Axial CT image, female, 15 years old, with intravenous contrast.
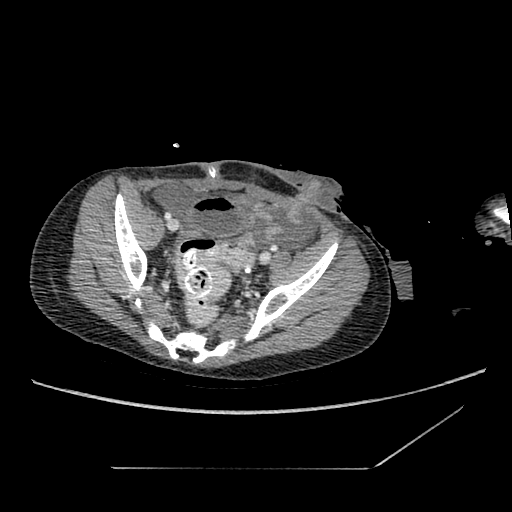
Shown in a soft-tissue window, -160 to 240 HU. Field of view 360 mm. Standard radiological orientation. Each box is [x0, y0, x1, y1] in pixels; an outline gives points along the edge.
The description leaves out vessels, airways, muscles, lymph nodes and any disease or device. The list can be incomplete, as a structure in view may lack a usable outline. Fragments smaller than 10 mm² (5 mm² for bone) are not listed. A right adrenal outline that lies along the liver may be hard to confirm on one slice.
On this slice:
[{"structure": "small intestine", "location": ["outline 260,202 262,202 266,206 273,220 282,228 283,233 278,233 274,239 271,242 269,242 264,234 266,224 258,217 253,226 253,234 256,244 256,246 254,247 250,243 246,235 246,226 248,223 248,215 252,206", "outline 293,205 297,208 302,217 302,222 298,225 292,223 286,216 288,209"]},
{"structure": "large intestine", "location": ["outline 196,236 217,240 240,236 249,245 247,264 240,271 230,273 231,284 218,298 187,296 179,287 175,271 176,249 183,240"]},
{"structure": "urinary bladder", "location": ["outline 211,196 225,196 236,202 244,212 246,218 245,226 238,232 227,236 213,236 194,228 188,219 188,212 191,206 198,200"]},
{"structure": "rectum", "location": ["outline 193,298 211,300 217,304 218,312 214,320 205,325 196,325 189,321 186,315 185,304 187,300"]},
{"structure": "bones", "location": ["outline 118,194 121,195 123,199 126,215 134,237 146,256 146,274 138,290 135,290 131,286 132,284 123,267 123,262 121,260 116,240 115,203", "[135, 298, 140, 307]", "outline 150,324 155,325 160,330 163,337 169,342 174,340 179,334 185,332 192,332 200,335 205,338 203,348 209,352 224,342 229,342 232,340 234,343 233,346 229,347 222,356 207,356 200,362 195,362 193,360 200,353 196,349 187,346 183,343 181,347 175,348 175,353 177,357 173,358 170,355 167,347 162,342 150,337", "outline 334,243 337,244 335,253 316,282 279,316 268,324 265,324 255,337 247,340 245,336 251,329 259,306 267,294 279,285 286,285 301,277 315,265", "[494, 209, 508, 222]"]},
{"structure": "skin surface", "location": ["outline 220,160 254,162 306,172 329,178 339,186 343,212 370,232 379,244 378,250 386,254 382,258 391,287 390,307 381,332 366,349 343,361 310,371 260,381 226,381 149,365 86,341 59,327 41,311 30,287 32,252 46,219 74,185 92,174 112,168", "outline 493,196 501,198 509,212 510,237 508,238 488,240 484,238 476,228 475,217 477,211 486,200"]}]